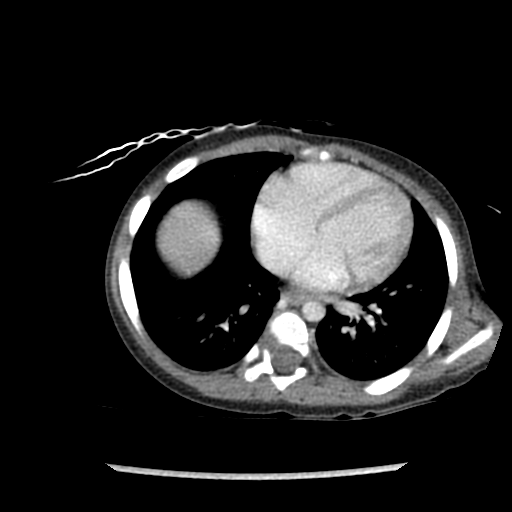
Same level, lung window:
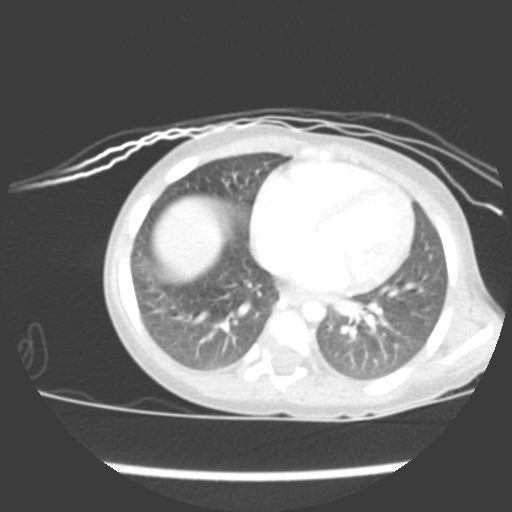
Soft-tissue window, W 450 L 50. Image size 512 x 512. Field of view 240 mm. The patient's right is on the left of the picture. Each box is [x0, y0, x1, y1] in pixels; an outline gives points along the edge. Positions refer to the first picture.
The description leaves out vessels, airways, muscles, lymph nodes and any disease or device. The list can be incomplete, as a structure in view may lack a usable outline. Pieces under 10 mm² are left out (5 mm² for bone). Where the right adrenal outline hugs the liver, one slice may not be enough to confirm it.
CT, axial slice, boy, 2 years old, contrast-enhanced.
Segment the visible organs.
| Structure | Location |
|---|---|
| Spinal canal | [272, 347, 297, 372] |
| Right lung | outline 256,152 276,152 289,157 263,180 249,216 249,251 273,277 278,297 261,332 242,356 227,365 194,369 172,358 152,338 142,320 132,280 130,257 134,239 150,207 169,184 212,160 with a hole 192,195 212,197 222,202 229,231 217,259 205,272 187,282 170,282 161,277 161,265 152,245 153,228 172,203 with a hole 246,302 250,309 243,316 238,316 238,307 with a hole 231,312 234,317 230,323 230,335 213,327 |
| Left lung | outline 413,202 421,207 441,241 447,270 447,288 441,312 421,348 405,363 376,377 351,377 326,360 318,345 316,331 329,312 347,319 339,332 347,335 349,342 357,339 356,327 361,322 369,327 370,334 376,332 378,325 388,325 376,301 364,304 354,298 381,286 409,255 414,236 with a hole 384,285 395,287 398,293 391,297 386,292 382,293 380,290 |
| Heart | outline 307,161 342,162 366,169 392,183 408,201 412,230 405,255 388,276 372,287 347,294 319,293 272,273 257,258 251,222 262,187 282,168 |
| Esophagus | [282, 287, 308, 305] |
| Liver | outline 188,201 206,208 222,226 220,240 214,255 201,270 194,273 185,273 172,265 163,255 158,242 159,229 166,215 178,204 |
| Bones | outline 123,261 127,263 131,278 133,294 137,309 135,315 137,327 128,315 121,298 119,287 119,269; [129, 196, 149, 234]; [166, 158, 196, 181]; [245, 350, 273, 381]; [247, 346, 258, 360]; [271, 312, 308, 355]; [271, 368, 305, 390]; [320, 152, 327, 159]; outline 404,368 409,372 405,379 395,387 380,394 371,394 366,391 366,389 376,381; outline 448,310 450,312 448,328 439,345 432,353 430,353 428,344 430,336 443,314; outline 437,219 440,219 444,223 454,242 457,258 457,276 455,282 453,283 450,279 446,254 442,238 438,229; outline 489,327 491,328 491,334 488,338 464,353 461,353 452,361 444,361 476,334 |
| Skin surface | outline 250,122 368,142 411,160 444,186 462,214 481,281 499,322 493,349 478,373 458,387 415,407 367,417 311,420 286,415 250,415 199,404 162,384 136,360 116,328 105,290 107,253 119,216 140,182 179,144 214,126 |